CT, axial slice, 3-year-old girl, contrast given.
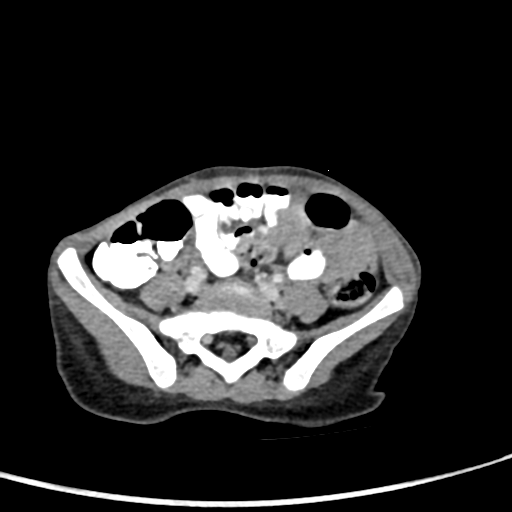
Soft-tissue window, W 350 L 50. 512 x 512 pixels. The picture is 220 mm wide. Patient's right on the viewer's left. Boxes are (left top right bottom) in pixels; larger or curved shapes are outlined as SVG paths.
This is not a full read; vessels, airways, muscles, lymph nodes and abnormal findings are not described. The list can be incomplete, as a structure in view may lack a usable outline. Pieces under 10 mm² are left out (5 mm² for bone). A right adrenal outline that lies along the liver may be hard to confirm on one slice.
Outlined structures:
[{"structure": "small intestine", "location": ["outline M243 179L302 191H326L341 197L354 217L362 221L375 238L377 270L360 268L329 283L293 280L287 275L286 268L298 253V247L291 243L279 245L269 236L259 233L243 236L237 241L234 256L238 268L228 276L215 275L196 258L174 270L162 269V262H172L188 244L195 228L194 214L183 197Z"]},
{"structure": "large intestine", "location": ["outline M165 198L181 200L194 220L192 230L176 256L169 261L160 259L158 271L132 289H118L101 279L92 268L98 246L121 222Z", "outline M257 235L265 236L275 243L277 246L276 255L274 259L269 263L252 269H245L238 262L236 256V246L241 239Z", "(284 245 297 258)", "outline M364 269L371 271L377 279V286L371 296L354 307H340L332 304L329 299L330 291L348 275L358 270Z"]},
{"structure": "bones", "location": ["outline M68 248L75 250L83 271L103 298L124 315L143 324L158 344L173 358L175 379L170 385L161 387L155 382L139 350L123 330L107 314L79 293L67 280L57 261Z", "outline M214 311L232 312L246 318L266 320L292 333L296 338L295 342L276 358L262 357L237 379L229 382L218 371L206 365L197 354L186 353L179 346L182 340L180 337L167 335L159 327L162 321L176 316L190 312L208 314Z with a hole M223 329H240L252 333L258 342L245 355L229 364L199 343V339L205 333Z", "outline M394 287L401 293L403 304L401 308L360 328L335 345L315 367L307 383L302 388L291 390L284 384L286 372L318 338L341 330L363 317Z"]},
{"structure": "skin surface", "location": ["outline M277 166L312 170L363 198L389 219L417 258L420 268L417 304L385 370L376 406L351 421L322 427L281 426L213 411L188 413L156 424L139 425L105 419L79 406L61 381L54 354L47 271L56 246L70 234L122 212L192 172L212 167Z"]}]